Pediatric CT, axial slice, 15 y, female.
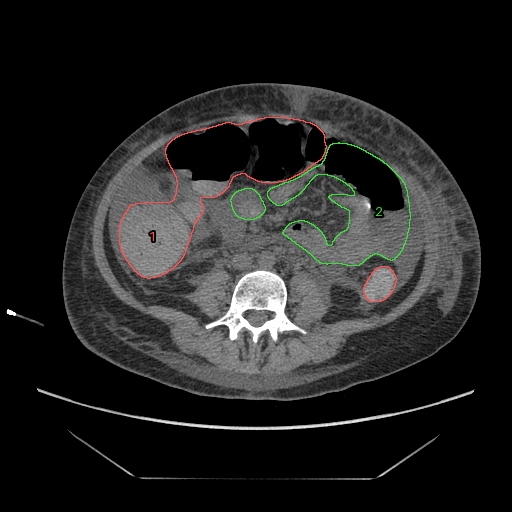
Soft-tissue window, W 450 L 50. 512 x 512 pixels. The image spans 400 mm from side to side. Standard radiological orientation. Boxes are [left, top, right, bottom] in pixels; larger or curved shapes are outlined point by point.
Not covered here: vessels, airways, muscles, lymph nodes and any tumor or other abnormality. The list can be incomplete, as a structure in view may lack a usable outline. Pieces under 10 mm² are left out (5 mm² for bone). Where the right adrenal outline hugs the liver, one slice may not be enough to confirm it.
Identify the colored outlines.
1: large intestine
2: small intestine
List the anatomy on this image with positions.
| Organ or tissue | Where |
|---|---|
| Large intestine | outline 264,117 293,118 316,125 325,137 326,148 322,158 283,181 261,182 244,173 234,176 219,195 200,198 203,211 194,224 181,260 155,277 138,274 121,251 119,225 131,204 169,202 174,198 177,182 166,158 167,144 187,132 225,122 241,124; outline 380,266 387,266 393,271 396,277 395,285 391,293 385,299 381,301 369,301 364,295 363,287 371,273 |
| Small intestine | outline 244,188 254,189 263,201 265,210 259,217 254,219 244,219 238,217 234,213 230,199 236,191; outline 338,142 357,146 379,158 405,184 409,228 402,250 392,260 375,253 359,265 321,263 282,233 289,223 304,220 317,227 330,245 347,228 349,211 328,196 353,195 354,192 333,176 316,175 298,195 282,205 276,205 267,196 270,188 320,164 329,145 |
| Bones | outline 260,270 278,276 283,282 285,287 283,312 296,328 279,331 275,338 267,329 264,329 258,334 255,341 252,332 246,327 241,328 234,339 230,337 230,330 223,323 208,327 228,312 239,281 247,274 with a hole 252,307 270,309 276,315 263,325 254,327 242,317 242,312 |
| Skin surface | outline 238,84 295,84 346,94 400,120 439,157 467,201 477,229 481,257 479,286 473,307 449,342 425,359 390,375 315,397 277,401 207,397 169,387 114,365 79,339 66,312 62,268 70,224 88,183 126,138 161,112 198,94 |